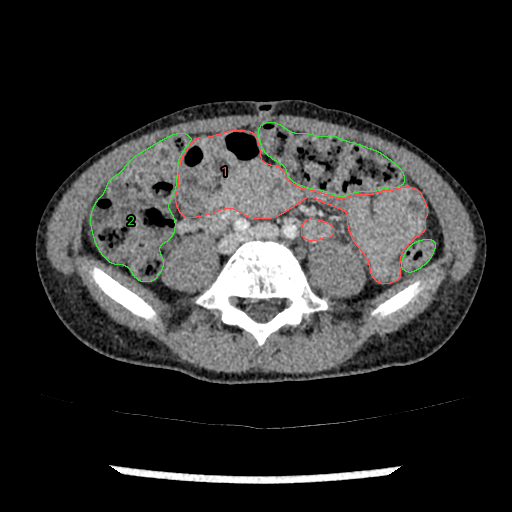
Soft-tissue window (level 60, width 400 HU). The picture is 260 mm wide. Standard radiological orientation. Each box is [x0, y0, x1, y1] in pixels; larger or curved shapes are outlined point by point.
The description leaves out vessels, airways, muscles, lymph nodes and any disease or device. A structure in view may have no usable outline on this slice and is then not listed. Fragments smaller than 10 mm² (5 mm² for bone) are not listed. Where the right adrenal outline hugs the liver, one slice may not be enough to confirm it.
Axial CT image, boy, 9 years old, contrast-enhanced.
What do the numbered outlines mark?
1: small intestine
2: large intestine
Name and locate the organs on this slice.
[{"structure": "large intestine", "location": ["outline 176,133 185,133 191,140 179,157 176,186 168,204 175,222 174,232 159,248 163,259 160,273 151,281 140,281 126,266 111,263 101,254 92,234 90,215 108,181 135,155", "outline 265,122 275,122 295,133 336,136 376,150 401,169 404,182 397,187 344,196 299,185 288,177 281,164 262,149 258,128", "[401, 239, 435, 272]"]},
{"structure": "small intestine", "location": ["outline 230,130 252,132 257,139 261,159 279,166 286,178 301,188 336,198 406,186 417,189 427,207 425,229 403,250 399,278 390,283 376,281 370,273 368,261 350,235 346,213 313,197 307,197 271,218 248,217 232,208 196,217 183,216 175,202 183,154 195,138", "[301, 218, 333, 241]"]},
{"structure": "skeleton", "location": ["outline 94,268 100,269 118,283 141,298 151,307 155,314 151,318 147,319 133,313 110,297 95,281 92,273", "outline 246,242 272,243 284,247 297,260 311,292 324,300 327,308 303,313 299,323 280,326 260,345 250,332 237,324 225,323 220,309 198,303 197,300 216,281 236,250 with a hole 230,295 287,297 292,303 267,323 260,324 233,307 228,301", "outline 414,284 417,284 416,287 420,289 402,307 383,316 379,312 375,314 372,313 381,304 384,304"]},
{"structure": "outer skin contour", "location": ["outline 280,100 310,102 373,122 429,155 467,193 483,225 485,262 477,291 454,333 436,351 406,365 340,377 247,384 214,383 176,371 123,362 80,341 52,307 36,261 38,226 48,202 60,185 87,159 112,142 178,110 219,101"]}]